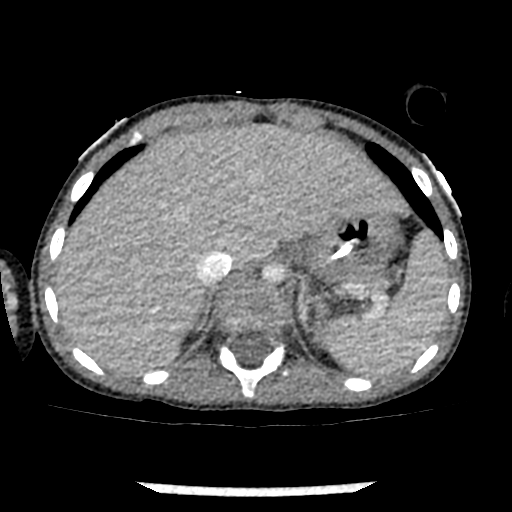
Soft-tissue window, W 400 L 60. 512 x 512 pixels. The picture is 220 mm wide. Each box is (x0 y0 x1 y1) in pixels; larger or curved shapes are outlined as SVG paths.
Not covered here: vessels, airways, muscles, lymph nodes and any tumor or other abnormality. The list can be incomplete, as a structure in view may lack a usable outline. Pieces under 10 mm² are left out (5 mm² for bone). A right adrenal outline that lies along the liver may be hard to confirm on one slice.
Axial CT, male aged 6, with intravenous contrast.
Outlined structures:
Liver: outline M256 124L315 134L350 150L388 182L409 213L401 216L380 209L358 211L285 241L267 256L245 265L235 264L223 251L208 252L198 259L194 269L205 289L201 305L171 359L146 369H123L88 355L64 324L56 287L64 248L85 210L115 175L156 144L183 134Z; 83.0 cm². Right lung at outline M135 147L139 149L101 181L78 213L74 215V211L77 204L86 193L92 181L103 166L118 153Z; 1.4 cm². Right adrenal gland: outline M210 290H212V297L206 320L197 331H193L201 318L206 297Z. Spinal canal at (232 329 270 362). The left adrenal gland is at outline M304 278L308 281L310 292L318 295L329 308V311L326 314L318 317L313 303L311 301L307 303L306 319L310 331L309 334H306L302 328L297 315L298 286L299 282Z; 1.6 cm². Stomach at outline M372 211L392 215L402 229L401 243L388 261L374 271L342 279L325 280L316 276L306 262L309 244L332 224L349 216Z; 9.1 cm². The left kidney is at (313 319 327 350). Spleen: outline M422 231L430 232L437 240L447 269V296L435 335L413 360L392 371L370 373L341 366L328 350V324L349 314L367 318L384 315L404 284L412 243Z; 16.2 cm². Pancreas: outline M384 268L387 270V276L389 280V285L384 290L370 293L368 286L365 284L343 281L371 274Z; 1.1 cm². Left lung at outline M369 144H374L382 148L405 167L417 187L431 205L441 227L440 234H438L418 214L400 187L373 159L367 149Z; 3.1 cm². Bones: (45 287 58 322); (49 228 64 259); (71 172 93 201); (73 348 102 374); (131 132 141 143); (144 371 168 384); outline M280 346H282L283 349L281 361L274 370L262 376L256 382L252 389L253 395L250 397L246 396L243 393L242 384L240 380L231 370L226 368L222 364L220 359L221 349L225 347L233 354L235 362L240 368L245 370H255L260 368L263 365L264 360L276 348Z; (345 378 370 391); (412 168 432 195); (412 345 437 372); (444 229 457 258); (447 283 459 312). The skin surface is at outline M201 94H234L259 99L302 98L341 106L394 132L429 161L459 213L469 254L471 295L459 342L447 364L428 383L396 399L363 409L192 411L146 400L117 399L87 389L71 379L45 353L17 339L1 308L4 304L0 282L1 251L20 257L34 248L72 171L84 153L107 130L160 102Z.